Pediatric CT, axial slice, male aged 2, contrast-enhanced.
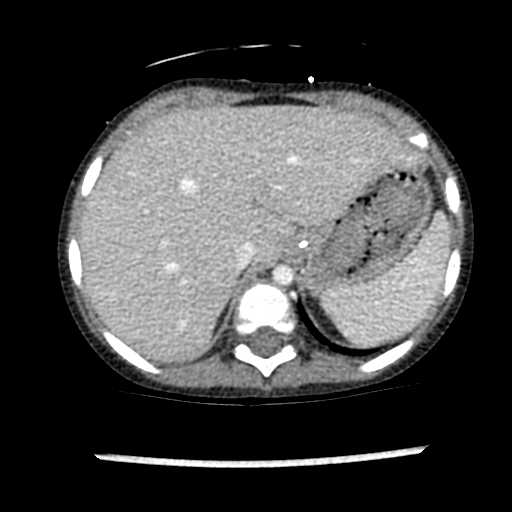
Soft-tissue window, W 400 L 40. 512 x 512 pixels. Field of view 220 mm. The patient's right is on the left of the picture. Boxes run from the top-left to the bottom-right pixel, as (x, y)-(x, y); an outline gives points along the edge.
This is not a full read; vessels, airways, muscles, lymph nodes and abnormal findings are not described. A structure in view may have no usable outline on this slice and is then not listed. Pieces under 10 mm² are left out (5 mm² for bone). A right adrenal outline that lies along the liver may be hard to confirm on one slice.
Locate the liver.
Outline (220, 107) (311, 107) (370, 115) (384, 121) (423, 157) (425, 164) (383, 167) (318, 232) (303, 227) (293, 234) (277, 260) (258, 267) (252, 261) (239, 273) (215, 319) (204, 349) (184, 361) (157, 360) (123, 340) (97, 311) (90, 296) (82, 253) (84, 216) (100, 176) (115, 152) (128, 139) (166, 114).
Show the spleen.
Outline (437, 210) (443, 211) (447, 220) (448, 259) (442, 284) (423, 319) (394, 341) (374, 345) (350, 343) (322, 307) (320, 294) (335, 284) (357, 285) (392, 268) (416, 245).
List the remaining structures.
- Vertebral canal: (250, 329)-(281, 356)
- Esophagus: (292, 233)-(313, 259)
- Stomach: outline (389, 167) (411, 168) (429, 185) (431, 210) (421, 233) (399, 259) (380, 273) (357, 282) (338, 281) (319, 290) (312, 288) (307, 284) (305, 275) (317, 236) (372, 178)
- Bone: (69, 240)-(81, 284); (82, 158)-(101, 195); outline (105, 332) (117, 338) (158, 371) (148, 371) (130, 362) (113, 348) (104, 335); outline (241, 344) (246, 346) (252, 354) (264, 359) (267, 359) (279, 353) (286, 346) (290, 346) (295, 355) (291, 359) (279, 363) (266, 376) (253, 364) (244, 361) (236, 356) (236, 348); (238, 284)-(292, 332); outline (408, 341) (411, 341) (412, 343) (409, 348) (392, 362) (372, 371) (364, 371) (361, 368) (366, 363); (410, 133)-(427, 147); (444, 251)-(459, 295); (446, 178)-(459, 211)
- Body surface (skin): outline (189, 77) (268, 82) (333, 80) (366, 84) (404, 100) (440, 136) (457, 162) (469, 191) (473, 215) (473, 257) (465, 294) (455, 316) (438, 341) (413, 365) (386, 381) (337, 393) (271, 399) (212, 399) (165, 393) (136, 385) (114, 371) (90, 346) (68, 308) (58, 270) (58, 227) (68, 187) (85, 154) (116, 114) (155, 88)